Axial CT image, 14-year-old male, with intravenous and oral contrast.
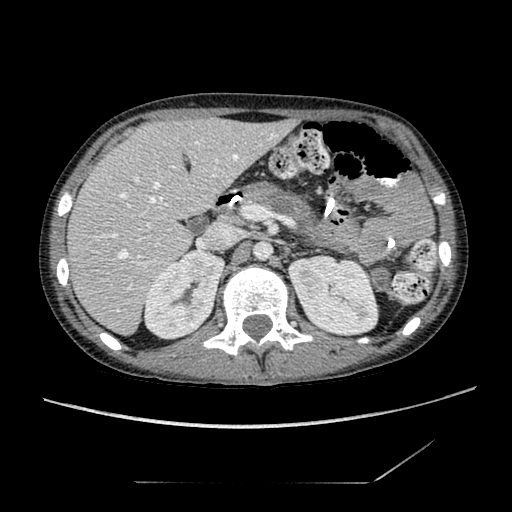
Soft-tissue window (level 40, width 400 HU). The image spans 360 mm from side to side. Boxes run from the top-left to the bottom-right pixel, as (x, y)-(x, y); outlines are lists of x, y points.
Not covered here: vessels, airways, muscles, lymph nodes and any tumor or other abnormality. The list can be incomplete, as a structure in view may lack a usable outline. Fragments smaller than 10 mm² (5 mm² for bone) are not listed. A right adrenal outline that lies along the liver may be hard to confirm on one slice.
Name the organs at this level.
Liver, right kidney, gallbladder, duodenum, stomach, spinal canal, pancreas, large intestine, left kidney and small intestine.
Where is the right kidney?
Outline (197, 250) (207, 251) (224, 261) (211, 312) (190, 333) (171, 338) (158, 337) (149, 332) (144, 321) (145, 303) (150, 288) (167, 266).
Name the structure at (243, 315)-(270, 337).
Spinal canal.
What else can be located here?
Liver: outline (204, 118) (249, 123) (287, 119) (298, 119) (299, 122) (225, 187) (208, 208) (177, 220) (192, 235) (191, 241) (181, 255) (155, 274) (144, 298) (137, 328) (131, 335) (122, 335) (96, 320) (84, 308) (72, 285) (67, 234) (75, 200) (97, 164) (139, 127) (158, 121)
Gallbladder: (186, 215)-(208, 234)
Duodenum: (213, 188)-(237, 214)
Stomach: (235, 180)-(281, 203)
Pancreas: outline (287, 191) (297, 195) (310, 209) (314, 218) (316, 231) (325, 243) (323, 247) (311, 245) (299, 236) (297, 232) (298, 223) (294, 217) (286, 213) (272, 211) (263, 205) (264, 201) (275, 198) (283, 192)
Large intestine: (268, 121)-(330, 179); (390, 237)-(437, 305)
Left kidney: outline (316, 255) (336, 260) (348, 259) (362, 268) (377, 307) (377, 320) (372, 329) (342, 336) (324, 331) (310, 321) (290, 279) (288, 266) (295, 260)
Small intestine: outline (330, 120) (365, 122) (409, 157) (421, 177) (435, 215) (436, 231) (433, 235) (417, 238) (395, 255) (368, 266) (358, 257) (326, 245) (319, 232) (319, 224) (324, 216) (326, 183) (333, 161) (330, 148) (323, 140) (322, 124)
Bones: (57, 259)-(68, 285); (58, 194)-(71, 215); outline (101, 333) (106, 333) (115, 339) (119, 343) (120, 348) (115, 350) (105, 344) (100, 337); outline (251, 267) (267, 270) (281, 280) (287, 293) (286, 321) (300, 334) (310, 336) (310, 340) (295, 343) (291, 349) (284, 348) (277, 340) (266, 340) (259, 344) (273, 323) (267, 314) (254, 313) (246, 316) (242, 322) (242, 329) (252, 341) (240, 345) (235, 354) (204, 345) (204, 342) (220, 334) (228, 322) (224, 291) (229, 281) (239, 272); (359, 338)-(367, 343); (402, 317)-(419, 334); (434, 193)-(444, 203); (439, 242)-(450, 265)
Skin surface: outline (207, 92) (293, 94) (350, 100) (393, 112) (419, 131) (457, 190) (467, 232) (467, 270) (461, 293) (443, 325) (422, 347) (399, 361) (339, 379) (299, 385) (228, 387) (179, 385) (122, 373) (97, 362) (71, 339) (48, 303) (38, 262) (44, 212) (60, 174) (92, 133) (114, 116) (154, 100)